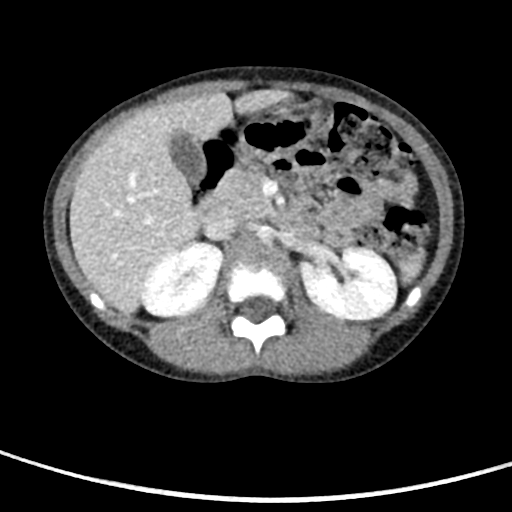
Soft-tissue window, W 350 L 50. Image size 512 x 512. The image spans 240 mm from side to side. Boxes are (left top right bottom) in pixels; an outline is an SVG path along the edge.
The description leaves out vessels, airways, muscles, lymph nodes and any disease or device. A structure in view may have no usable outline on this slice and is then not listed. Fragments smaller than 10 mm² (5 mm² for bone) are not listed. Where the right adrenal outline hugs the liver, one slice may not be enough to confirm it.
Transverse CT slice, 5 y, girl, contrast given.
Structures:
- Spinal canal: (240 297 276 323)
- Liver: outline M261 89L284 90L289 94L261 109L235 112L233 119L204 139L182 125L168 130L165 137L167 157L187 186L199 230L196 236L163 252L145 268L137 305L131 313H125L93 286L76 259L69 229L70 204L74 181L81 166L112 130L144 109L211 92H223L233 102L243 94Z; about 43.7 cm² on this slice
- Gallbladder: (168 129 205 183); about 3.2 cm² on this slice
- Spleen: outline M424 251L426 253V258L421 272L411 283L404 286L402 285L400 280V271L402 266L408 260Z; about 1.2 cm² on this slice
- Stomach: outline M313 112H318L322 116V124L319 129L304 142L284 151L270 155H259L250 151L241 140L242 130L246 123L251 120Z; about 5.5 cm² on this slice
- Pancreas: (218 168 272 220); about 4.7 cm² on this slice
- Duodenum: (197 191 226 221); (235 143 248 159); about 1.6 cm² on this slice
- Small intestine: outline M305 145L312 146L363 177H382L397 172L416 175L418 189L413 203H387L360 231L356 243L340 248L272 224L268 218L286 202V194L281 183L260 162Z; about 20.1 cm² on this slice
- Large intestine: outline M226 127L233 128L238 134L237 141L232 149L234 161L217 184L205 194L200 195L197 187L206 178L208 169L207 158L203 149V145L207 139L219 130Z; outline M332 99L361 106L384 120L412 148L416 155V164L407 170L396 169L379 175H367L337 162L314 145L311 142L325 124L323 105Z; outline M390 205L415 207L422 210L429 218L432 228L431 241L399 263H393L380 251L361 239L365 229Z; about 20.9 cm² on this slice
- Right kidney: outline M200 241L213 244L222 252L217 281L208 300L196 311L182 316L162 317L149 313L142 303L148 270L168 253Z; about 10.0 cm² on this slice
- Left kidney: outline M352 246L365 247L376 252L385 260L395 277V302L388 311L377 317L359 320L337 317L316 305L304 288L301 262L325 268L341 284L347 283L352 274L343 262L342 254L345 248Z; about 10.7 cm² on this slice
- Skeleton: (91 294 103 308); (229 264 283 301); outline M272 316H278L282 320L284 324V331L280 335L276 334L268 336L262 342L258 351L256 350L253 342L249 338L235 335L232 329V323L238 317H243L252 324L257 325Z; (407 288 419 305)
- Outer skin contour: outline M235 65L306 67L368 86L413 114L437 139L455 169L463 198L464 234L452 284L418 336L397 356L369 373L332 383H292L259 377L195 383L164 377L132 363L101 342L75 315L54 278L44 242V200L54 170L75 139L107 110L143 90L198 70Z